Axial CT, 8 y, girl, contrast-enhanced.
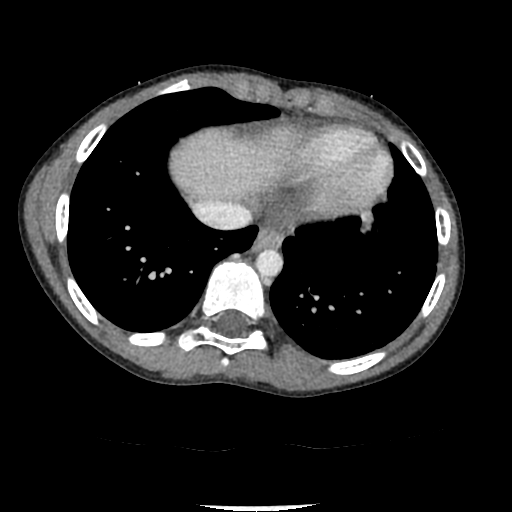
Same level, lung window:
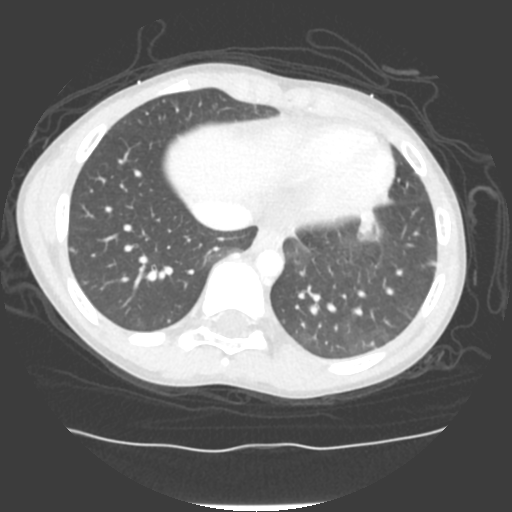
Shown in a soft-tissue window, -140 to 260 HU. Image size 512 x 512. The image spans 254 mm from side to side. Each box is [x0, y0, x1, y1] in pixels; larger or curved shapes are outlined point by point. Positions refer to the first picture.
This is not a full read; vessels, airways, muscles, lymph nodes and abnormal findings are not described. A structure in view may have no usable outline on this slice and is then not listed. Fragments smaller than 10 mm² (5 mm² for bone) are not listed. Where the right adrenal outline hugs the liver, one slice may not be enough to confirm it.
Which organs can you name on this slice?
Right lung, liver, spinal canal, esophagus, left lung and heart.
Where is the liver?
Outline 282,123 304,125 283,166 279,179 280,194 257,215 232,200 188,202 174,184 169,171 169,157 185,137 213,127 230,127 240,134 249,134.
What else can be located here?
- Right lung: outline 201,88 217,88 240,102 271,106 277,113 244,121 206,123 178,135 165,152 165,175 187,209 204,226 222,232 254,226 257,232 246,249 230,251 211,266 197,300 178,321 152,331 125,329 92,304 70,266 68,225 72,189 88,157 123,116 159,96 with a hole 165,265 172,269 169,276 153,282 146,277 152,269 160,271
- Spinal canal: [213, 310, 248, 337]
- Esophagus: [250, 229, 282, 253]
- Left lung: outline 392,146 423,183 433,209 437,257 431,263 435,267 431,286 407,326 383,345 350,357 315,355 286,332 270,303 270,289 284,269 282,245 307,226 349,223 357,225 357,235 361,240 377,240 380,228 375,211 390,201 388,191 394,179
- Heart: outline 322,118 348,120 377,133 389,150 393,175 383,195 364,210 311,220 300,211 282,180 302,133 310,123
- Bones: [55, 194, 68, 241]; outline 69,279 74,281 94,309 97,317 97,323 91,322 78,309 74,303 68,290; outline 100,125 103,125 105,127 103,134 87,157 82,161 78,161 76,158 76,154 82,140 94,128; [129, 332, 164, 346]; [161, 80, 189, 92]; outline 200,327 207,328 211,332 227,338 247,338 253,332 260,331 265,342 265,346 260,349 246,348 231,354 225,352 216,345 209,343 200,343 188,350 182,348 179,344 180,337 188,330 196,330; outline 225,262 244,263 250,267 251,272 259,280 263,299 263,312 261,315 254,318 236,308 222,309 211,315 206,315 204,301 209,282 217,267; outline 375,353 383,353 383,356 376,363 364,370 351,374 337,374 330,370 331,366 335,363 349,361; outline 403,143 405,143 406,145 410,144 418,151 424,161 426,168 425,173 423,175 416,171 404,155 402,150; outline 441,274 444,276 444,285 441,293 431,311 425,316 422,312 422,308 436,278; [436, 208, 450, 244]
- Skin surface: outline 212,64 251,68 285,78 339,86 369,96 407,124 439,167 459,211 464,245 463,279 447,323 428,349 404,369 360,387 306,397 276,395 222,383 158,383 125,370 93,348 67,322 43,290 24,251 18,225 20,193 36,162 69,127 107,99 167,73